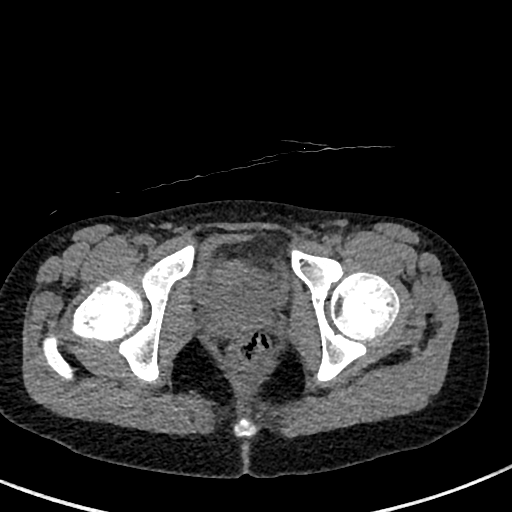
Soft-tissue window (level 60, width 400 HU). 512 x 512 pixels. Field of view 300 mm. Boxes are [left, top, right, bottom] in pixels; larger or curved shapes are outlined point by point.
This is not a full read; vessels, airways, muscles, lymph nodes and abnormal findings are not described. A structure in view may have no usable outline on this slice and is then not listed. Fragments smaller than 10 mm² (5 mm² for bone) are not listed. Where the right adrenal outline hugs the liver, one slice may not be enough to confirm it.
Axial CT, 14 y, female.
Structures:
- Urinary bladder: outline 214,233 245,233 255,236 248,240 221,243 213,248 208,263 209,283 213,286 240,292 267,290 274,286 277,281 276,263 283,260 289,276 286,302 283,306 220,305 200,303 195,300 193,282 198,250 203,239
- Rectum: outline 252,330 265,331 273,341 273,348 249,393 244,395 230,372 225,350 229,341 236,335
- Uterus and cervix: outline 213,307 266,309 274,313 275,319 272,325 268,327 243,329 233,334 219,337 211,331 207,322 207,312; outline 226,259 246,260 258,265 266,274 265,285 259,289 237,289 214,283 211,280 212,269 217,263
- Right proximal femur: outline 48,335 55,336 56,348 72,371 71,378 66,379 62,377 46,361 42,348 42,339; outline 108,280 117,280 126,284 139,296 142,303 142,316 139,323 129,334 115,340 98,341 76,336 70,329 76,309 95,288
- Left femoral head: outline 359,272 374,274 384,279 393,288 399,301 398,311 392,325 383,334 370,340 354,339 346,335 336,325 330,311 337,285 346,277
- Other bones: outline 189,245 193,248 190,270 170,286 165,301 157,344 158,375 151,381 143,380 133,372 126,358 120,353 120,344 150,321 152,306 142,285 145,274 165,257; outline 294,250 308,255 325,257 340,265 341,277 330,284 323,301 324,316 335,335 339,334 348,340 358,342 366,350 364,354 353,359 336,375 325,381 319,380 317,377 322,362 322,339 312,293 308,285 293,270 292,252
- Skin surface: outline 216,200 263,200 319,210 395,216 417,222 441,236 469,269 487,319 489,371 483,397 474,414 449,434 417,449 333,471 264,479 207,479 106,463 75,453 1,417 0,287 1,281 26,250 49,232 85,218 135,216